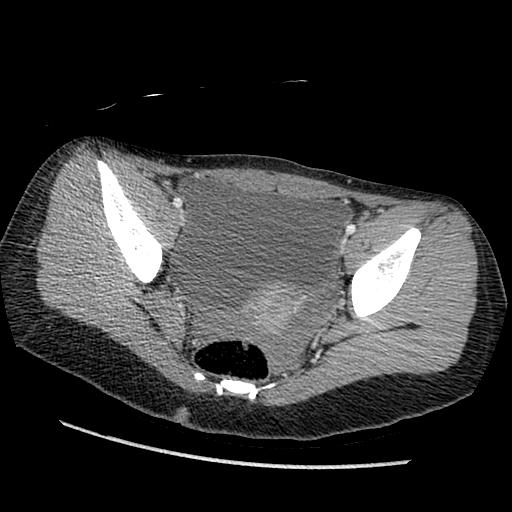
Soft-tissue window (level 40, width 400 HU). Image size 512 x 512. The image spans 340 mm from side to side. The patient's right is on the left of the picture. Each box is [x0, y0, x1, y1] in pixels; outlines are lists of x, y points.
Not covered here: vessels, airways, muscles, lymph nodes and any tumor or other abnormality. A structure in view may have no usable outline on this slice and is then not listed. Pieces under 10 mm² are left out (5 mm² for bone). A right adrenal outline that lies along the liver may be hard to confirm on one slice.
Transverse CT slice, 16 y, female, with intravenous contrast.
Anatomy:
- Urinary bladder: outline 185,175 214,180 242,191 272,192 301,200 331,199 346,204 355,213 340,234 331,282 320,289 305,289 280,279 271,279 256,286 237,309 192,307 184,297 170,264 186,219 185,204 177,188 178,180
- Rectum: outline 220,338 247,340 259,346 264,351 269,364 268,379 261,383 255,383 213,376 196,368 192,362 194,350 205,342
- Uterus and cervix: outline 273,281 292,286 300,293 302,299 300,307 291,322 282,331 269,335 257,330 250,323 246,316 245,308 249,298 260,286
- Bones: outline 98,161 103,162 111,170 132,209 161,245 162,255 159,269 148,282 143,282 130,269 107,225; [194, 373, 203, 380]; outline 225,379 251,383 257,389 270,384 273,385 271,387 259,390 253,398 250,398 248,396 248,392 236,393 230,391 225,387 222,388 221,393 218,393 216,390 216,385 218,385; outline 412,227 420,232 420,239 401,287 381,309 367,315 366,319 358,316 353,309 351,300 351,283 354,274 367,261
- Skin surface: outline 86,136 110,138 172,154 272,156 371,182 452,198 470,214 486,237 506,297 495,344 476,384 466,396 448,407 379,429 344,433 316,441 259,441 193,431 146,415 27,352 14,337 1,296 1,233 32,177 46,159 64,144